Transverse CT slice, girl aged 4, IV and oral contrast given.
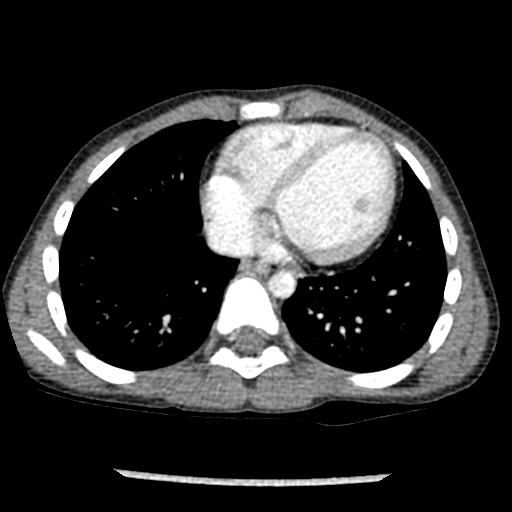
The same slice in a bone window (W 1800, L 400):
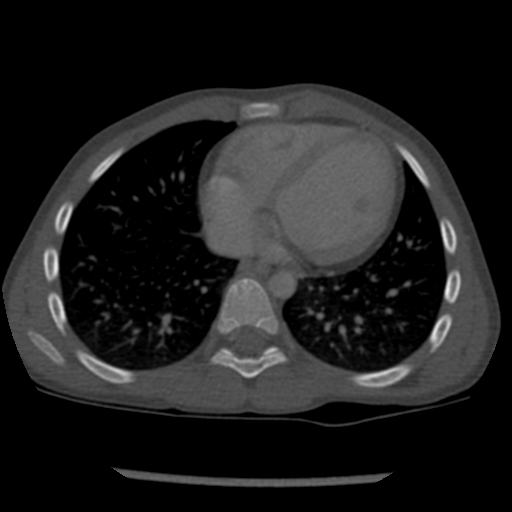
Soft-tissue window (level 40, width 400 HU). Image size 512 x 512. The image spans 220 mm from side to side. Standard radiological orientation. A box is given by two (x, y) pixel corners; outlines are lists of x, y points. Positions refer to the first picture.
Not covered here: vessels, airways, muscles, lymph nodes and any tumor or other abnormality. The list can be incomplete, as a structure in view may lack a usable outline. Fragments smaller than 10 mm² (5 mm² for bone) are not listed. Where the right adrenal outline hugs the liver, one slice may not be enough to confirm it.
Anatomy:
The spinal canal is at (237, 332)-(264, 353). Right lung at outline (196, 120) (233, 124) (232, 131) (205, 156) (197, 182) (201, 222) (197, 235) (212, 253) (233, 261) (233, 274) (223, 287) (209, 330) (190, 353) (149, 369) (114, 365) (96, 355) (68, 321) (60, 281) (60, 251) (64, 235) (78, 203) (123, 154) (166, 128) with a hole (164, 313) (172, 315) (172, 332) (160, 335) (157, 331). Left lung: outline (406, 165) (425, 190) (439, 227) (445, 283) (437, 315) (424, 341) (392, 365) (369, 371) (334, 365) (296, 340) (282, 315) (282, 308) (300, 288) (312, 290) (314, 279) (330, 278) (356, 269) (383, 244) (400, 211) with a hole (308, 306) (321, 310) (324, 319) (319, 321) (308, 316) (305, 313) with a hole (357, 314) (364, 319) (360, 334) (353, 331) (353, 318). Heart: outline (265, 123) (338, 126) (369, 134) (386, 147) (395, 176) (389, 213) (375, 237) (361, 251) (327, 264) (308, 264) (259, 251) (240, 256) (228, 255) (210, 246) (205, 235) (201, 205) (206, 180) (235, 131). The esophagus is at (241, 257)-(268, 274). The skeleton is at (28, 330)-(63, 364); (42, 247)-(58, 281); (47, 292)-(65, 334); (54, 202)-(72, 233); outline (79, 350) (93, 356) (96, 359) (110, 366) (130, 372) (132, 381) (126, 383) (114, 383) (101, 378) (89, 370) (80, 361) (77, 355) (77, 352); outline (119, 148) (122, 148) (122, 152) (119, 156) (97, 178) (93, 181) (90, 181) (88, 179) (96, 166); outline (273, 346) (276, 347) (285, 356) (285, 361) (267, 367) (253, 377) (244, 377) (234, 369) (218, 363) (213, 363) (211, 360) (211, 358) (222, 348) (231, 351) (236, 357) (240, 359) (257, 359) (266, 349); outline (244, 277) (256, 280) (262, 287) (278, 322) (275, 333) (269, 333) (260, 327) (248, 323) (242, 324) (227, 333) (221, 333) (218, 330) (217, 325) (228, 289) (236, 280); (241, 102)-(279, 117); outline (400, 365) (408, 366) (410, 368) (409, 372) (401, 379) (383, 387) (365, 387) (358, 385) (353, 380) (353, 378) (358, 375) (379, 372); outline (396, 144) (404, 147) (418, 161) (430, 183) (429, 187) (427, 187) (420, 180) (409, 163) (397, 149); (429, 314)-(452, 351); (440, 218)-(457, 253); (444, 270)-(461, 303). Outer skin contour at outline (294, 84) (330, 86) (382, 106) (420, 133) (442, 159) (471, 219) (497, 301) (497, 336) (479, 376) (463, 390) (428, 403) (379, 405) (337, 402) (292, 413) (193, 413) (98, 403) (64, 395) (40, 383) (28, 370) (17, 347) (1, 303) (4, 299) (1, 279) (42, 202) (70, 160) (109, 126) (169, 98) (206, 89) (251, 89).